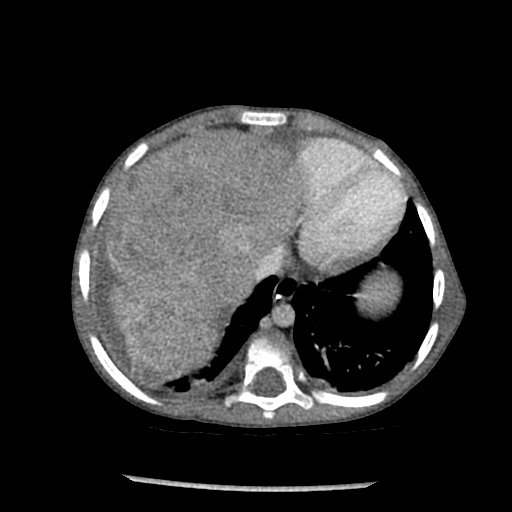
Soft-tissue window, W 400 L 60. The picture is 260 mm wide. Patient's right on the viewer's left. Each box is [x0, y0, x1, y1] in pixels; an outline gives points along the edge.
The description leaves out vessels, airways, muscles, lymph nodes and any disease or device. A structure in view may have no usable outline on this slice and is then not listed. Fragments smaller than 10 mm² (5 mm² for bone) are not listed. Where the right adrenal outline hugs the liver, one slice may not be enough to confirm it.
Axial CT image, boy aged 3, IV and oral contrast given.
On this slice:
Spinal canal: outline 267,368 277,370 281,374 284,383 284,387 281,392 271,396 264,396 260,394 254,387 254,380 257,373 260,370
Right lung: outline 271,275 276,276 279,281 279,290 273,297 271,310 259,321 256,331 233,359 210,381 204,378 192,378 186,391 176,391 171,387 168,384 170,382 184,376 190,376 208,364 215,355 232,314 250,295 255,286
Left lung: outline 409,201 415,207 431,252 433,286 427,331 412,359 392,378 370,389 339,391 326,379 311,375 302,364 294,343 296,312 291,303 292,296 300,284 317,285 378,258 398,232 with a hole 378,259 403,276 405,291 393,315 382,320 365,320 355,314 350,294 361,276 373,265 372,262 with a hole 314,343 326,347 329,368 323,364
Heart: outline 313,137 336,138 355,146 389,171 407,195 405,211 395,233 376,255 325,276 307,267 298,250 302,211 298,150 304,141
Esophagus: outline 281,276 294,277 296,279 296,287 290,298 283,300 274,300 274,287
Liver: outline 220,130 241,131 265,138 291,158 299,184 293,237 286,248 275,249 265,256 256,271 254,284 234,308 207,360 172,379 146,379 128,361 104,293 101,244 110,202 122,179 147,156 179,140; outline 380,269 385,269 394,274 401,287 400,293 394,303 389,307 369,307 365,305 359,297 360,286 367,278
Bones: [79, 252, 89, 296]; [92, 190, 108, 224]; outline 92,338 95,338 99,342 111,362 132,385 145,396 155,401 155,403 148,402 136,397 126,390 111,376 95,353 92,344; [126, 144, 146, 166]; outline 252,345 265,348 270,352 278,354 282,364 284,366 287,365 291,369 293,382 300,392 313,400 313,404 310,407 306,408 295,402 286,402 271,410 271,416 267,417 265,415 267,411 256,403 237,399 228,405 226,404 226,399 228,397 236,397 244,392 257,397 275,398 282,394 287,388 282,372 271,365 266,365 257,370 248,383 244,382 246,377 246,366 253,363 249,360 248,355; outline 248,112 281,113 285,116 285,121 283,123 270,125 248,122 247,123 242,120 242,117 244,113; outline 324,393 345,397 360,397 376,393 382,393 383,398 378,402 370,405 360,407 348,407 320,402 315,396 315,394; [374, 150, 399, 174]; [416, 324, 437, 365]; [418, 206, 434, 243]; [433, 271, 444, 305]
Skin surface: outline 227,104 302,108 331,116 384,142 408,166 423,189 461,282 464,311 454,335 429,372 403,396 376,413 338,424 284,428 228,427 170,419 133,405 111,389 96,372 80,343 71,306 72,263 82,221 103,175 123,150 146,133 194,110